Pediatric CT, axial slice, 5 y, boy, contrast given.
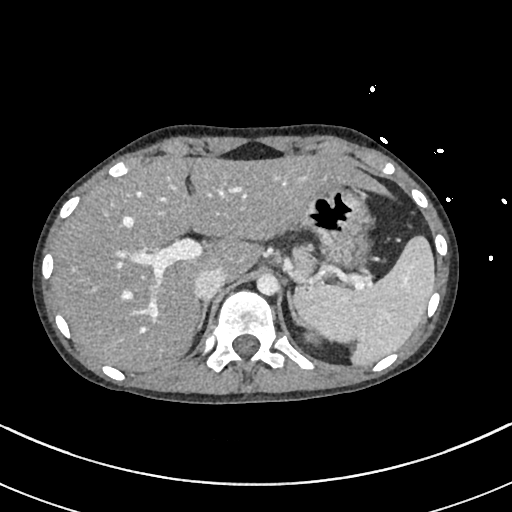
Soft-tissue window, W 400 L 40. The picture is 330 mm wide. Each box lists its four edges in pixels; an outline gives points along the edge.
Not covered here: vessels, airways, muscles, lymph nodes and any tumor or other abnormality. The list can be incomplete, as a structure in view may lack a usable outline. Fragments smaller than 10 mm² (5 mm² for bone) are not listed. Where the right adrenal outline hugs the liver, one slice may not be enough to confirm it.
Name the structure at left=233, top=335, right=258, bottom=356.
Spinal canal.
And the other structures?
Liver: outline (294, 156) (316, 156) (349, 165) (381, 184) (391, 197) (358, 187) (331, 187) (313, 198) (278, 233) (264, 239) (250, 239) (262, 244) (261, 253) (235, 279) (228, 281) (217, 268) (200, 272) (193, 282) (199, 301) (195, 330) (185, 352) (170, 363) (146, 370) (123, 369) (96, 359) (78, 343) (54, 298) (54, 243) (62, 225) (92, 190) (165, 159) (257, 161); 154.9 cm²
Right adrenal gland: left=196, top=303, right=206, bottom=330
Left adrenal gland: outline (287, 291) (290, 292) (292, 305) (298, 318) (311, 329) (301, 325) (297, 325) (295, 323) (289, 309) (286, 294)
Pancreas: left=292, top=247, right=317, bottom=276; 2.2 cm²
Spleen: outline (416, 236) (426, 239) (433, 258) (434, 281) (425, 310) (398, 348) (374, 361) (355, 365) (352, 357) (358, 341) (337, 341) (322, 336) (299, 315) (293, 296) (297, 291) (315, 285) (333, 285) (354, 291) (368, 288) (389, 272) (407, 242); 38.1 cm²
Stomach: outline (335, 189) (353, 193) (364, 203) (369, 214) (370, 248) (365, 261) (356, 267) (330, 262) (320, 238) (311, 229) (298, 225) (302, 214) (314, 199); 16.3 cm²
Left kidney: left=304, top=332, right=320, bottom=345
Bones: left=42, top=254, right=52, bottom=277; left=55, top=315, right=69, bottom=337; left=60, top=197, right=79, bottom=217; left=102, top=366, right=123, bottom=380; left=109, top=162, right=127, bottom=176; outline (239, 292) (256, 294) (268, 305) (275, 334) (268, 350) (272, 354) (279, 354) (283, 357) (281, 366) (273, 367) (261, 359) (252, 359) (260, 347) (260, 341) (248, 332) (236, 336) (231, 343) (233, 350) (240, 358) (238, 360) (230, 360) (218, 371) (208, 365) (208, 359) (216, 350) (218, 341) (215, 336) (212, 346) (206, 351) (206, 341) (214, 334) (226, 300); outline (284, 336) (287, 338) (289, 344) (298, 353) (308, 360) (313, 367) (310, 369) (304, 369) (300, 367) (286, 353) (275, 346) (277, 341); left=373, top=354, right=396, bottom=370; left=383, top=163, right=394, bottom=173; left=412, top=190, right=427, bottom=207; left=428, top=293, right=439, bottom=315; left=435, top=235, right=446, bottom=254
Skin surface: outline (180, 124) (228, 128) (297, 124) (342, 126) (380, 143) (412, 170) (443, 206) (455, 236) (459, 259) (453, 307) (430, 351) (408, 369) (363, 389) (310, 399) (261, 403) (205, 404) (153, 399) (104, 387) (75, 371) (48, 337) (34, 300) (32, 267) (42, 228) (60, 197) (91, 169) (137, 138)